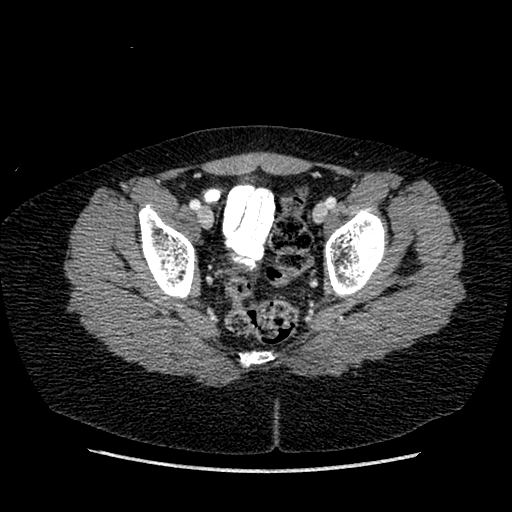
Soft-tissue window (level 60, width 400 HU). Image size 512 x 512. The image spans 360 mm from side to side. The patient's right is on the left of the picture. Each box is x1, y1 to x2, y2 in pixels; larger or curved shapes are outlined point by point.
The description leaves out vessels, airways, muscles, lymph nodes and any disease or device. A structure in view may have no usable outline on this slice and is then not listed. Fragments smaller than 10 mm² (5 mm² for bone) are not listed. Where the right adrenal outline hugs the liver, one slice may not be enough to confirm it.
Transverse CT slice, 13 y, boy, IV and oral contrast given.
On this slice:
| Organ or tissue | Where |
|---|---|
| Small bowel | x1=202 y1=188 x2=221 y2=203; outline [240, 183, 266, 187, 274, 196, 275, 209, 263, 244, 263, 255, 256, 262, 256, 268, 252, 271, 240, 267, 231, 259, 221, 230, 228, 193] |
| Large bowel | outline [304, 185, 308, 187, 308, 193, 301, 216, 313, 237, 309, 253, 313, 256, 314, 261, 309, 268, 290, 282, 282, 286, 275, 286, 268, 280, 265, 272, 266, 267, 275, 257, 269, 246, 269, 238, 273, 223, 282, 212, 280, 198, 292, 194, 297, 188] |
| Rectum | outline [233, 276, 245, 276, 253, 285, 252, 293, 241, 301, 244, 307, 266, 299, 278, 299, 287, 302, 297, 310, 296, 328, 289, 338, 275, 345, 265, 345, 251, 333, 237, 334, 226, 327, 225, 316, 232, 306, 232, 299, 226, 293, 225, 286, 226, 282] |
| Bone | outline [147, 204, 166, 225, 183, 235, 194, 250, 192, 282, 189, 292, 184, 297, 164, 292, 155, 280, 144, 256, 139, 214]; x1=240 y1=352 x2=273 y2=365; outline [366, 209, 381, 222, 384, 231, 383, 254, 369, 278, 359, 289, 349, 294, 339, 294, 330, 282, 325, 246, 337, 229, 359, 211] |
| Body surface (skin) | outline [246, 124, 305, 128, 382, 142, 426, 158, 468, 166, 498, 184, 510, 217, 510, 294, 487, 363, 466, 400, 454, 412, 402, 437, 358, 449, 226, 457, 155, 447, 118, 437, 58, 413, 45, 400, 20, 354, 1, 294, 1, 223, 32, 196, 123, 154, 198, 130] |